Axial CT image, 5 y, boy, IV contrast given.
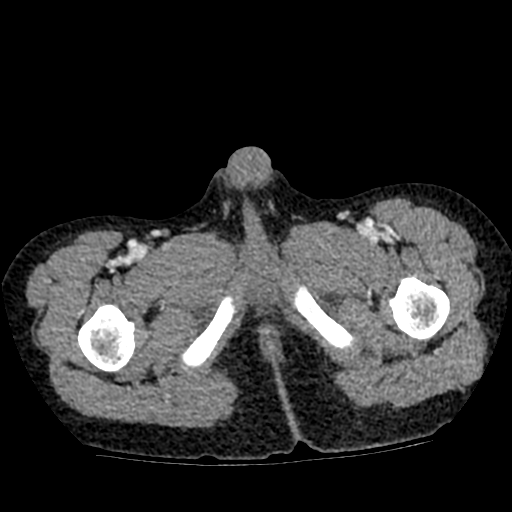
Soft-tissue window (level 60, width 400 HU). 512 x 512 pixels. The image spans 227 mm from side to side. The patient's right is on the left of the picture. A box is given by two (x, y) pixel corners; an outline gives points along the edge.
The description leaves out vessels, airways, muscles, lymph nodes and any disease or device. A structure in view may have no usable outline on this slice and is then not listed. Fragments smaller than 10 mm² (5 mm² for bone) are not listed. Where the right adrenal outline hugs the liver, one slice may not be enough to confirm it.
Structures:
[{"structure": "right proximal femur", "location": ["outline (106, 304) (118, 307) (134, 325) (134, 351) (127, 363) (114, 371) (101, 369) (89, 361) (82, 353) (77, 339) (80, 326) (88, 320) (99, 306)"]},
{"structure": "left proximal femur", "location": ["outline (406, 277) (415, 277) (426, 284) (439, 288) (449, 300) (449, 309) (442, 326) (436, 333) (425, 339) (410, 336) (397, 326) (393, 318) (389, 301) (396, 294) (401, 280)"]},
{"structure": "other bones", "location": ["outline (227, 297) (231, 299) (230, 303) (233, 307) (233, 312) (229, 322) (209, 355) (198, 365) (188, 365) (183, 359) (183, 354) (206, 329) (213, 319) (222, 300)", "outline (301, 287) (304, 287) (306, 289) (326, 315) (339, 324) (352, 337) (349, 345) (337, 347) (330, 343) (298, 310) (295, 304) (295, 298) (297, 292)"]},
{"structure": "skin surface", "location": ["outline (244, 149) (262, 152) (296, 187) (319, 197) (347, 196) (400, 183) (447, 188) (478, 207) (510, 241) (511, 272) (507, 298) (510, 303) (495, 343) (470, 393) (453, 416) (437, 430) (412, 441) (360, 451) (328, 453) (297, 449) (274, 457) (243, 461) (170, 459) (117, 453) (92, 446) (72, 432) (47, 402) (26, 367) (1, 302) (1, 276) (19, 251) (41, 232) (79, 218) (100, 215) (157, 218) (174, 214) (193, 203) (220, 168)"]}]